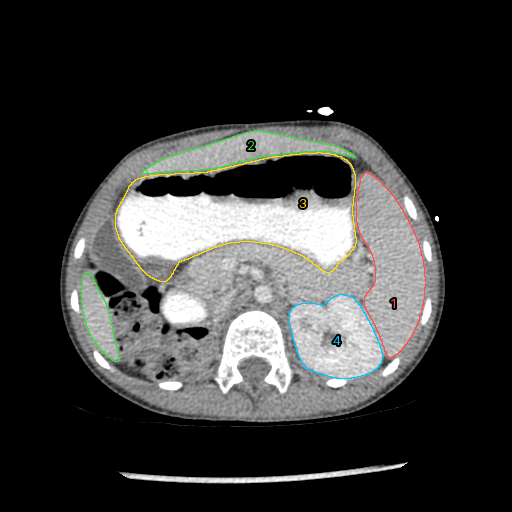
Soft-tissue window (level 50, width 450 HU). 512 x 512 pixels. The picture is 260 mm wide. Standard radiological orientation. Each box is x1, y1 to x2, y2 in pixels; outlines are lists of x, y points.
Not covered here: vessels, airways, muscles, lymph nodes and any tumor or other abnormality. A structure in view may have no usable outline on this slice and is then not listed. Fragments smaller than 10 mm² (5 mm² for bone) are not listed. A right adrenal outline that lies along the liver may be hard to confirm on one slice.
Axial CT, 7-year-old girl, with intravenous and oral contrast.
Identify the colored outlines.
1: spleen
2: liver
3: stomach
4: left kidney
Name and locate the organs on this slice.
Liver: outline [86, 271, 92, 275, 97, 288, 106, 303, 118, 351, 118, 361, 112, 360, 99, 348, 92, 339, 86, 326, 81, 303, 82, 279, 84, 272]; outline [254, 130, 338, 146, 355, 157, 329, 151, 302, 151, 261, 156, 210, 169, 142, 173, 150, 165, 168, 156]
Large bowel: outline [87, 253, 101, 269, 131, 284, 142, 287, 148, 283, 159, 283, 165, 290, 159, 303, 159, 313, 171, 326, 212, 322, 220, 325, 215, 356, 202, 380, 159, 381, 122, 363, 110, 310, 88, 267]
Gallbladder: outline [110, 216, 113, 218, 114, 232, 119, 244, 144, 279, 144, 283, 141, 285, 133, 283, 100, 266, 95, 262, 90, 254, 90, 243, 94, 231]
Stomach: outline [316, 152, 341, 156, 351, 164, 355, 174, 352, 214, 356, 243, 330, 272, 285, 248, 240, 241, 219, 245, 182, 260, 166, 281, 159, 281, 139, 267, 118, 237, 115, 213, 128, 186, 137, 178, 206, 172, 273, 156]
Duodenum: x1=160 y1=289 x2=207 y2=325
Pancreas: outline [240, 243, 280, 249, 325, 274, 334, 272, 344, 261, 355, 262, 365, 269, 369, 283, 360, 297, 337, 292, 322, 301, 299, 299, 290, 295, 288, 280, 283, 272, 261, 261, 242, 260, 234, 266, 228, 287, 211, 299, 205, 299, 178, 285, 178, 274, 191, 261, 213, 250]
Vertebral canal: x1=239 y1=358 x2=270 y2=381
Left kidney: outline [338, 294, 351, 296, 358, 302, 379, 342, 383, 356, 381, 363, 365, 375, 336, 378, 311, 371, 302, 364, 296, 351, 289, 324, 291, 308, 300, 303, 323, 305]
Spleen: outline [365, 172, 378, 179, 402, 208, 419, 243, 424, 266, 424, 299, 419, 320, 407, 343, 389, 358, 364, 306, 364, 297, 375, 280, 374, 261, 356, 222, 358, 187]
Bone: x1=70 y1=290 x2=79 y2=311; x1=74 y1=238 x2=84 y2=258; x1=94 y1=351 x2=110 y2=368; x1=159 y1=381 x2=181 y2=390; outline [254, 310, 265, 312, 279, 326, 284, 353, 291, 371, 289, 382, 285, 391, 281, 392, 274, 384, 265, 381, 271, 364, 264, 357, 252, 354, 243, 357, 236, 366, 242, 380, 223, 392, 216, 378, 228, 329, 238, 316]; x1=327 y1=378 x2=346 y2=387; x1=382 y1=358 x2=399 y2=375; x1=404 y1=197 x2=416 y2=219; x1=421 y1=299 x2=431 y2=324; x1=423 y1=241 x2=431 y2=261
Body surface (skin): outline [319, 115, 353, 126, 374, 139, 415, 188, 433, 222, 443, 262, 443, 306, 433, 339, 414, 369, 381, 399, 353, 413, 324, 420, 272, 425, 168, 417, 148, 411, 111, 390, 88, 368, 74, 347, 64, 321, 60, 297, 62, 259, 68, 237, 99, 184, 128, 153, 163, 136, 204, 126, 278, 122]